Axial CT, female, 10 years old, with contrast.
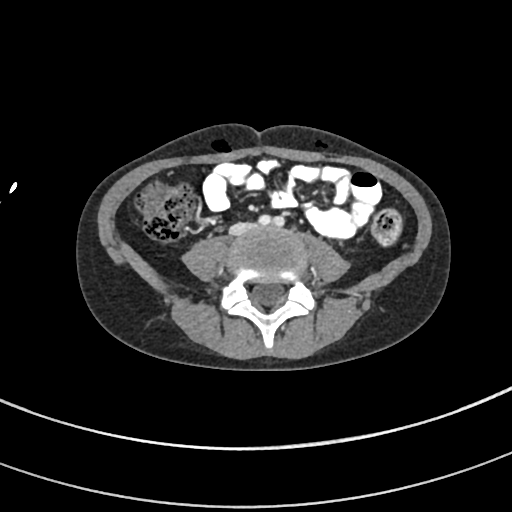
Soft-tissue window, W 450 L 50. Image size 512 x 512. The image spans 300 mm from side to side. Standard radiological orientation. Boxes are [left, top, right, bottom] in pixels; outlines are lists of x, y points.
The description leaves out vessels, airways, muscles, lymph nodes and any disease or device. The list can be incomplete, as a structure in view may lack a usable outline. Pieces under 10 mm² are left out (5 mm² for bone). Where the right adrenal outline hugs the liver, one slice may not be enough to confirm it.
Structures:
The large intestine is at outline 154,181 172,187 187,182 194,189 196,197 195,212 183,227 182,235 171,242 153,239 145,233 143,230 144,217 133,202 134,196 145,185; [371, 207, 402, 247]; 13.4 cm². Small intestine at outline 264,159 276,159 281,165 269,172 266,186 271,190 283,188 290,168 300,164 346,168 351,172 369,171 380,181 383,195 367,222 347,239 319,234 299,207 273,209 264,191 246,191 242,185 227,184 229,208 215,212 209,210 202,182 217,164 245,163 254,169 256,162; 27.8 cm². Bones: outline 240,269 251,269 259,274 256,277 245,280 242,285 250,303 262,314 272,314 283,306 288,300 290,289 297,281 310,292 313,299 313,307 306,314 288,317 276,328 271,347 265,345 261,330 249,318 231,314 222,306 223,290 237,277; [280, 271, 295, 279]. Skin surface at outline 220,124 241,124 257,131 284,124 307,126 360,144 412,172 439,201 451,242 447,282 433,312 410,335 384,349 340,363 291,371 236,371 186,365 143,353 117,339 91,312 78,280 76,236 82,211 96,187 121,166 185,134.